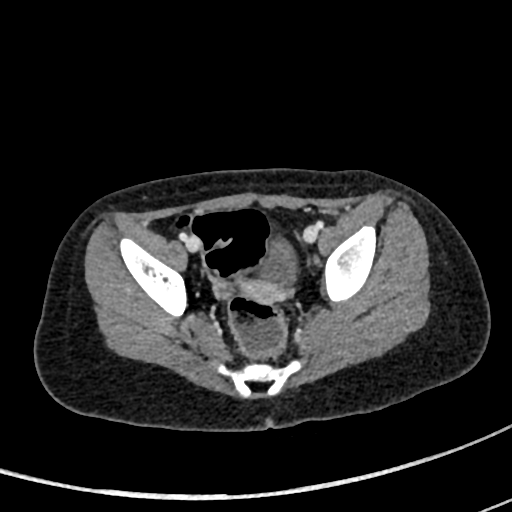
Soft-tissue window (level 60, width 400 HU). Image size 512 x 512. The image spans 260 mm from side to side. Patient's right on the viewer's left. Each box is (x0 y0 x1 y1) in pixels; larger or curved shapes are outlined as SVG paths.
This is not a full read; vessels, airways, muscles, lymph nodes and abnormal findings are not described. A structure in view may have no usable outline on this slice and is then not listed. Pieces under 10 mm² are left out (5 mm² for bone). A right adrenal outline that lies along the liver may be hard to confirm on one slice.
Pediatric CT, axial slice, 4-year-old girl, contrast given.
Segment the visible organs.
Large intestine: outline M241 208H256L267 217L270 233L266 252L254 270L234 281H225L207 269L199 238L188 231L175 229L173 221L183 212L200 215Z
Rectum: outline M234 294L247 296L274 308L279 313L287 328V343L279 355L270 359L258 360L248 357L242 351L230 327L228 317V299Z
Uterus and cervix: (240 282 286 304)
Urinary bladder: (257 234 297 287)
Skeleton: outline M125 238L130 239L151 256L180 275L184 283L186 296V304L180 315L175 316L166 311L148 295L132 275L121 254L120 244Z; outline M295 361L299 363V368L292 372L285 379L278 391L272 394L268 393V391L274 384V379H245L243 382L250 391L249 394L246 396L243 395L236 388V385L231 375L222 373L218 369L220 366H223L230 373H242L248 366L265 365L273 370H281Z; outline M364 226L372 227L375 232V249L368 274L355 293L344 300L334 301L328 295L326 288L325 266L327 260L338 246Z
Outer skin contour: outline M255 168L366 170L405 184L436 205L469 247L485 287L490 331L478 362L467 373L445 385L379 411L250 433L137 427L81 415L57 402L38 376L34 338L54 256L77 217L103 196L135 184L198 172Z